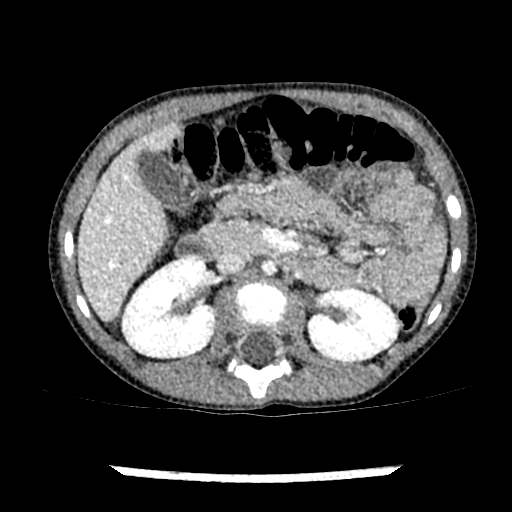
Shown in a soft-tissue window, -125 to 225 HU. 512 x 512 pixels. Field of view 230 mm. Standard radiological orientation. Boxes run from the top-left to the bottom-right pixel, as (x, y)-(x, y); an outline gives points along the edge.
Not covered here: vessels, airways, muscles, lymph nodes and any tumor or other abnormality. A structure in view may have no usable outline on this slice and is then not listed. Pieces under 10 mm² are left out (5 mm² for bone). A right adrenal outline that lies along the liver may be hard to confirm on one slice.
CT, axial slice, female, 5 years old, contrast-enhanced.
Anatomy:
The spinal canal is at outline (253, 330) (263, 330) (269, 333) (275, 345) (273, 356) (268, 361) (262, 364) (253, 363) (249, 361) (244, 355) (244, 339) (246, 335). Liver at outline (168, 124) (175, 124) (179, 130) (167, 147) (142, 148) (134, 160) (141, 184) (165, 217) (166, 232) (155, 256) (127, 290) (117, 315) (104, 321) (91, 304) (80, 274) (77, 248) (82, 218) (98, 182) (118, 156) (142, 136). The gallbladder is at outline (144, 150) (153, 151) (161, 155) (180, 180) (188, 196) (191, 207) (191, 211) (187, 216) (183, 217) (164, 206) (153, 196) (143, 183) (138, 173) (137, 156). Pancreas: outline (237, 219) (243, 219) (252, 223) (260, 231) (260, 235) (253, 239) (249, 244) (249, 259) (236, 252) (226, 252) (221, 254) (218, 250) (216, 241) (209, 234) (201, 230) (201, 228) (207, 224) (222, 223). The duodenum is at outline (193, 233) (205, 234) (214, 241) (217, 250) (217, 256) (213, 260) (193, 256) (179, 257) (176, 255) (176, 242) (181, 237); outline (254, 241) (260, 241) (264, 245) (281, 252) (296, 255) (299, 259) (299, 264) (294, 267) (288, 265) (278, 265) (269, 254) (251, 253) (250, 249). Small intestine at outline (384, 162) (415, 169) (417, 179) (437, 199) (447, 229) (446, 252) (435, 289) (414, 295) (397, 307) (367, 289) (345, 285) (312, 287) (296, 270) (301, 265) (300, 256) (303, 254) (328, 254) (347, 266) (365, 270) (367, 260) (382, 258) (397, 245) (393, 239) (373, 246) (357, 238) (345, 238) (326, 223) (274, 223) (259, 210) (243, 211) (230, 218) (219, 218) (213, 214) (216, 205) (228, 194) (236, 191) (251, 195) (267, 194) (281, 178) (290, 174) (338, 166) (368, 171) with a hole (360, 177) (371, 179) (375, 186) (371, 214) (398, 221) (402, 227) (400, 233) (386, 228) (357, 226) (338, 209) (332, 194) (338, 192) (344, 183). Large intestine: outline (273, 94) (281, 94) (309, 106) (356, 112) (383, 120) (410, 139) (416, 148) (415, 154) (408, 162) (379, 161) (368, 169) (353, 164) (311, 167) (286, 173) (266, 185) (247, 180) (231, 181) (214, 187) (203, 201) (194, 204) (179, 175) (160, 152) (169, 148) (184, 123) (198, 119) (213, 129) (219, 129) (230, 124) (244, 108); outline (426, 294) (429, 294) (430, 297) (416, 327) (411, 331) (404, 331) (402, 329) (396, 311) (399, 308) (403, 307) (411, 299). Right kidney: outline (184, 258) (201, 260) (205, 272) (199, 284) (173, 298) (170, 312) (175, 318) (181, 318) (198, 305) (209, 306) (214, 313) (212, 335) (202, 349) (190, 355) (177, 358) (145, 355) (129, 344) (122, 331) (121, 319) (126, 306) (150, 276) (169, 263). The left kidney is at outline (340, 288) (368, 292) (391, 309) (399, 330) (390, 346) (373, 357) (353, 362) (331, 359) (316, 349) (308, 332) (311, 317) (320, 312) (339, 325) (347, 320) (348, 313) (339, 307) (319, 306) (315, 296). Bones at (64, 232)-(73, 256); (77, 296)-(89, 316); outline (232, 360) (235, 360) (237, 365) (245, 364) (255, 370) (260, 370) (270, 365) (278, 365) (282, 360) (285, 360) (290, 368) (290, 371) (288, 373) (284, 372) (279, 377) (273, 379) (267, 385) (263, 396) (258, 398) (252, 395) (247, 383) (243, 379) (235, 375) (234, 368) (231, 371) (229, 370) (229, 366); outline (264, 284) (277, 289) (285, 298) (286, 302) (283, 307) (283, 312) (279, 314) (280, 318) (274, 323) (271, 322) (268, 325) (260, 321) (252, 323) (246, 320) (242, 314) (242, 311) (246, 308) (243, 305) (241, 306) (237, 301) (239, 291) (247, 290) (255, 286) (262, 286); (428, 304)-(441, 323); (446, 196)-(460, 218); (451, 248)-(460, 271). Skin surface: outline (304, 81) (358, 84) (387, 92) (417, 109) (443, 138) (463, 173) (475, 212) (475, 263) (459, 310) (442, 335) (414, 364) (383, 391) (358, 403) (318, 408) (274, 407) (219, 414) (187, 409) (140, 391) (112, 372) (88, 349) (70, 324) (54, 290) (48, 240) (54, 206) (66, 178) (100, 130) (121, 112) (146, 98) (194, 86).